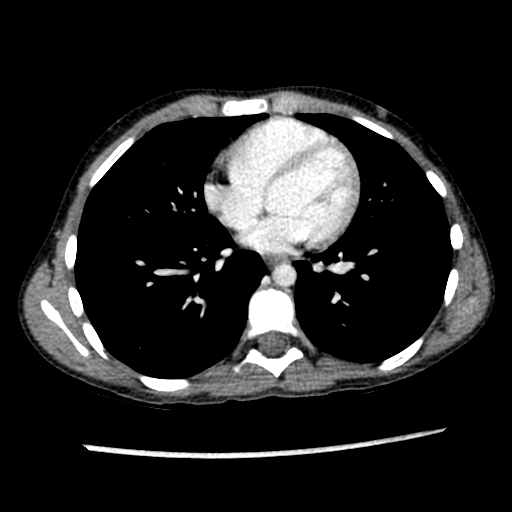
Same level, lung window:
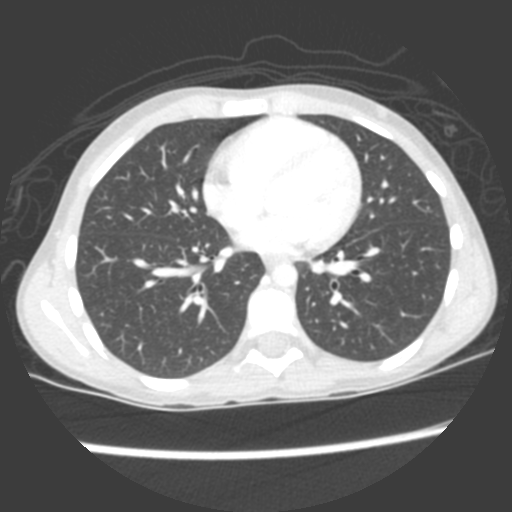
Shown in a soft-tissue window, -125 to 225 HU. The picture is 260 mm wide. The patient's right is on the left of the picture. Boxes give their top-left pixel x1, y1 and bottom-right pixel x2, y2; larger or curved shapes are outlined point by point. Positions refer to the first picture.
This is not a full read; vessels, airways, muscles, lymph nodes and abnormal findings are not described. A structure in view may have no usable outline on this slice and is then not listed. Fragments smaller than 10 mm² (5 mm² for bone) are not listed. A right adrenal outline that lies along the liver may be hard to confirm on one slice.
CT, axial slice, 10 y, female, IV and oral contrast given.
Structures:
- Vertebral canal: x1=259 y1=332 x2=287 y2=354
- Right lung: outline [236, 116, 259, 118, 219, 145, 209, 161, 202, 186, 207, 214, 225, 229, 231, 240, 231, 244, 222, 248, 213, 260, 213, 270, 218, 272, 235, 252, 249, 251, 259, 256, 265, 272, 247, 300, 245, 324, 239, 338, 226, 355, 186, 377, 155, 377, 142, 373, 104, 345, 84, 308, 76, 284, 78, 234, 86, 201, 116, 162, 155, 127, 193, 118] with a hole [179, 259, 185, 259, 189, 265, 202, 270, 197, 284, 190, 276, 164, 278, 152, 272, 156, 267, 180, 267] with a hole [196, 291, 208, 303, 201, 320, 198, 318, 198, 305, 192, 303, 183, 311, 180, 309, 185, 298]
- Left lung: outline [303, 114, 331, 114, 345, 118, 393, 141, 420, 168, 443, 206, 449, 226, 451, 261, 441, 303, 417, 338, 378, 361, 354, 361, 324, 351, 308, 337, 296, 314, 296, 262, 308, 263, 317, 274, 329, 272, 337, 276, 356, 267, 356, 262, 346, 259, 342, 251, 337, 253, 335, 261, 328, 263, 315, 257, 333, 245, 349, 228, 360, 206, 362, 192, 360, 170, 350, 149, 333, 133, 300, 118] with a hole [335, 290, 350, 304, 348, 307, 329, 301]
- Heart: outline [272, 117, 299, 120, 328, 132, 346, 147, 357, 168, 359, 198, 355, 212, 342, 231, 318, 251, 269, 253, 244, 247, 207, 206, 206, 178, 220, 151, 252, 126]
- Esophagus: x1=264 y1=255 x2=288 y2=268
- Bone: outline [43, 300, 46, 301, 57, 311, 67, 329, 76, 340, 87, 350, 86, 355, 83, 355, 77, 349, 68, 335, 46, 315, 42, 309, 41, 304]; x1=64 y1=236 x2=76 y2=266; x1=68 y1=288 x2=82 y2=315; x1=83 y1=324 x2=105 y2=356; outline [129, 139, 131, 139, 131, 144, 113, 162, 102, 176, 97, 181, 92, 183, 92, 177, 97, 169, 122, 143]; x1=142 y1=377 x2=186 y2=391; x1=223 y1=98 x2=267 y2=115; outline [292, 348, 298, 350, 301, 353, 301, 356, 291, 361, 278, 375, 273, 374, 269, 370, 256, 363, 246, 360, 246, 357, 251, 350, 257, 351, 266, 358, 276, 359, 283, 357]; x1=249 y1=290 x2=295 y2=335; outline [356, 118, 362, 118, 376, 124, 387, 131, 390, 134, 390, 136, 387, 137, 367, 127, 359, 122]; outline [418, 340, 420, 341, 418, 348, 404, 362, 391, 369, 382, 369, 381, 366, 386, 360, 398, 354]; x1=427 y1=172 x2=445 y2=195; x1=445 y1=270 x2=458 y2=303; x1=450 y1=225 x2=462 y2=247
- Body surface (skin): outline [290, 85, 334, 88, 378, 104, 408, 123, 439, 156, 477, 222, 491, 262, 495, 294, 489, 316, 480, 330, 441, 361, 390, 387, 343, 392, 316, 399, 264, 399, 212, 407, 143, 405, 74, 379, 46, 361, 30, 343, 20, 323, 19, 291, 52, 224, 70, 178, 94, 141, 124, 114, 162, 94, 190, 88, 253, 90]